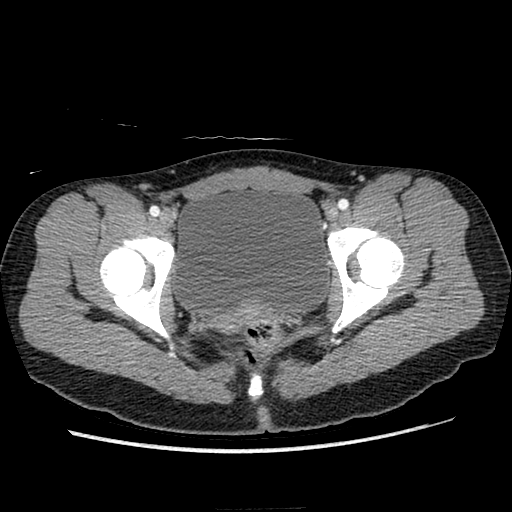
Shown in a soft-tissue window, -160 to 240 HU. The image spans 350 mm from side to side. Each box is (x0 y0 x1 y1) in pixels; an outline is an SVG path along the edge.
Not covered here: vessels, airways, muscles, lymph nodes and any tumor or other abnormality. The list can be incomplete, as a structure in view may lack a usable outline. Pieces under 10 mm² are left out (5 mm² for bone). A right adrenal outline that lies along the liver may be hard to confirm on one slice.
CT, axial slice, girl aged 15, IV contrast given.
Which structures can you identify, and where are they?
- Right femoral head: (100 249 144 294)
- Urinary bladder: outline M240 191L296 194L315 204L329 271L325 296L315 307L305 311L281 312L252 299L235 311L210 313L189 309L175 297L172 284L180 251L179 220L183 208L199 198Z
- Uterus and cervix: outline M250 302L258 303L262 308V312L259 315L249 319L238 332L229 335L217 331L208 326L207 319L210 316L234 314Z
- Rectum: (236 319 280 367)
- Left femoral head: (358 238 402 286)
- Other bones: outline M144 237H156L166 241L171 245L174 252L159 303L160 321L167 334L166 337L120 309L113 298L115 294L127 295L140 287L147 291L153 287L155 282L153 264L141 253L138 254L123 246L125 240Z; (249 376 261 395); outline M347 227L366 228L376 232L378 236L367 241L364 240L347 256L345 265L348 277L354 283L363 280L371 286H385L388 292L385 297L360 316L334 332L332 329L342 310L343 294L339 274L333 262L327 240L332 232Z
- Skin surface: outline M257 146L280 148L348 164L431 170L466 185L487 211L511 266L510 296L492 349L385 415L356 419L315 431L245 438H182L151 433L105 413L77 407L38 383L20 354L1 296V251L28 206L49 190L69 182L147 172L213 152Z